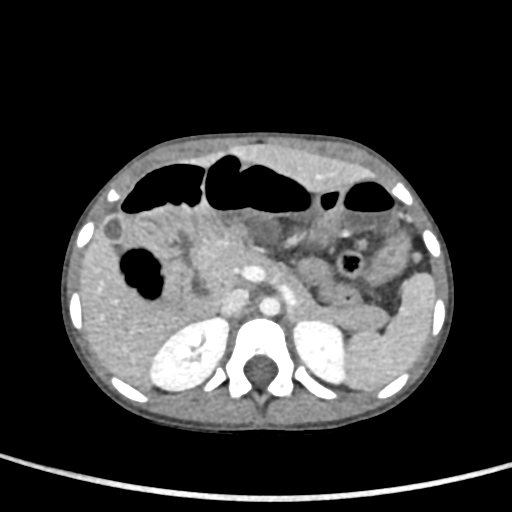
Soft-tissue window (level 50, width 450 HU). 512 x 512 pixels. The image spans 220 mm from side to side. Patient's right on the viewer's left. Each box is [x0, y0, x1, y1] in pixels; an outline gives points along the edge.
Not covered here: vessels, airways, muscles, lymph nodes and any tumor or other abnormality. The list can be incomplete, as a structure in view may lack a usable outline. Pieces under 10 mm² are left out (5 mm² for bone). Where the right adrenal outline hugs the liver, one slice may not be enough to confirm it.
Axial CT, 5 y, girl, with contrast.
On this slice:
| Structure | Location |
|---|---|
| Spinal canal | outline 255,355 268,356 276,364 277,370 275,377 265,385 252,384 244,373 245,363 249,358 |
| Liver | outline 96,232 110,250 119,279 132,294 186,321 161,342 151,357 147,369 153,387 151,391 136,389 111,372 98,358 88,339 80,297 80,275 87,248; [184, 152, 221, 165]; outline 254,143 276,144 336,158 360,165 374,173 314,191 303,182 278,169 230,150 235,146 |
| Gallbladder | outline 111,212 119,213 123,217 126,227 125,237 122,241 118,243 106,242 100,230 100,226 103,219 107,214 |
| Spleen | outline 418,272 428,273 434,284 431,324 420,354 405,372 377,389 351,387 346,382 348,340 364,331 373,331 383,336 401,306 407,280 |
| Stomach | outline 337,186 343,186 339,202 339,224 337,231 328,245 324,247 309,246 306,243 306,239 316,215 318,195 325,190; outline 401,229 407,233 410,241 409,256 405,266 396,276 384,283 379,285 372,285 368,283 364,278 364,270 369,260 397,231 |
| Pancreas | outline 224,244 248,248 281,264 322,306 340,308 373,305 384,310 389,319 383,326 368,328 342,327 316,319 298,320 292,312 297,302 291,289 285,284 277,287 270,284 266,279 266,270 258,264 244,265 235,286 218,290 208,279 205,257 213,248 |
| Duodenum | outline 176,161 206,168 203,198 195,217 203,246 203,270 208,283 220,296 220,306 215,315 195,321 190,321 180,310 183,283 168,250 117,208 141,174 159,164 |
| Small intestine | outline 126,219 153,237 171,258 180,280 177,314 136,295 121,279 116,268 112,246 123,243 127,238; outline 225,153 269,166 304,185 315,196 311,221 306,225 282,217 282,236 275,244 221,242 206,250 198,224 198,211 205,198 208,167; outline 370,177 380,180 393,194 397,202 396,213 399,226 394,231 386,234 367,231 348,232 342,223 344,190 349,183 |
| Large intestine | outline 312,256 324,259 331,267 331,275 336,280 355,288 361,294 363,302 348,305 325,305 321,303 316,296 316,287 314,285 306,284 300,278 295,268 296,262 303,258; outline 345,249 356,250 360,252 364,257 364,263 361,273 355,279 342,277 335,269 336,257 341,250 |
| Right kidney | outline 213,317 225,320 229,326 227,344 214,371 203,382 189,389 166,390 158,387 150,377 150,368 161,346 182,328 |
| Left kidney | outline 304,321 330,324 341,332 344,345 345,378 340,383 332,384 323,380 300,357 294,343 293,329 297,323 |
| Bones | [70, 293, 81, 328]; [77, 222, 93, 247]; [112, 378, 147, 402]; [204, 367, 225, 391]; outline 257,318 270,320 283,331 285,346 293,363 292,388 288,395 279,396 268,390 268,386 278,374 278,366 265,353 254,354 243,366 243,373 251,387 238,397 233,397 230,393 230,378 226,371 226,365 232,356 237,333 245,323; [295, 366, 335, 399]; [378, 374, 407, 398]; [392, 183, 412, 204]; [423, 230, 440, 256]; [433, 300, 444, 334] |
| Skin surface | outline 244,132 320,134 362,144 384,158 407,181 439,229 452,271 451,324 445,343 427,375 391,409 326,432 208,433 177,429 147,421 118,404 96,384 78,358 64,324 61,277 72,232 88,204 121,169 155,146 194,135 |